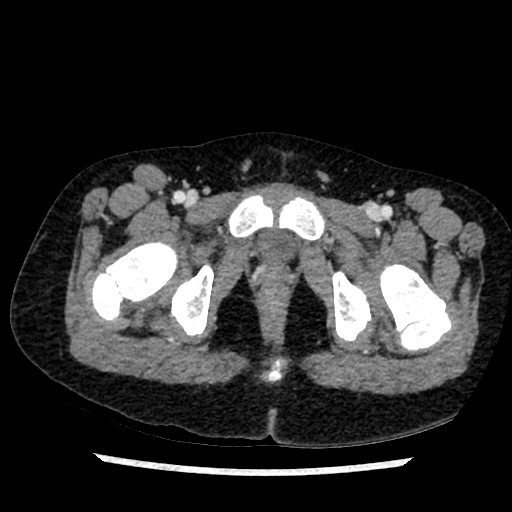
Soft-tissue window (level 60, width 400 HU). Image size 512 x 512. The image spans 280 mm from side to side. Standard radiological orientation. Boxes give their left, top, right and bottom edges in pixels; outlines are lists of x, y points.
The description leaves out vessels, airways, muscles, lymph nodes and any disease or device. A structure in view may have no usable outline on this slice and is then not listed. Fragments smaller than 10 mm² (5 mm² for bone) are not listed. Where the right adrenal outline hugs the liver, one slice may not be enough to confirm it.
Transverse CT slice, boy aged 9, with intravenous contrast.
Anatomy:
The upper right femur is at outline (154, 241) (167, 244) (175, 251) (178, 261) (172, 275) (158, 290) (143, 298) (133, 301) (124, 297) (116, 318) (107, 320) (101, 317) (94, 307) (91, 296) (96, 277) (127, 252). The bladder is at left=257, top=229, right=296, bottom=261. Rectum: left=259, top=283, right=290, bottom=307. Prostate gland at left=262, top=262, right=288, bottom=282. Upper left femur at outline (394, 263) (413, 270) (446, 304) (450, 326) (428, 347) (412, 350) (401, 346) (398, 342) (395, 317) (379, 282) (383, 269). The remaining bones are at left=171, top=265, right=213, bottom=335; left=229, top=195, right=273, bottom=236; left=269, top=370, right=280, bottom=379; left=279, top=197, right=323, bottom=239; left=332, top=272, right=371, bottom=340. Body surface (skin) at outline (253, 132) (302, 136) (392, 166) (453, 180) (485, 197) (510, 224) (510, 298) (487, 363) (470, 394) (450, 419) (419, 433) (353, 447) (307, 449) (269, 441) (211, 439) (175, 428) (139, 423) (95, 405) (49, 378) (23, 353) (10, 322) (14, 285) (45, 215) (59, 193) (78, 173) (100, 160) (126, 152) (187, 146).